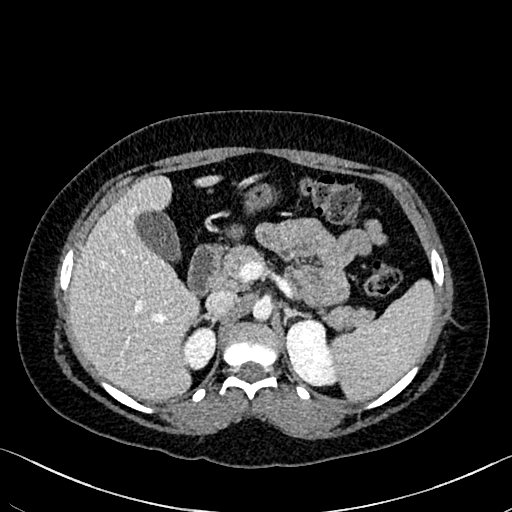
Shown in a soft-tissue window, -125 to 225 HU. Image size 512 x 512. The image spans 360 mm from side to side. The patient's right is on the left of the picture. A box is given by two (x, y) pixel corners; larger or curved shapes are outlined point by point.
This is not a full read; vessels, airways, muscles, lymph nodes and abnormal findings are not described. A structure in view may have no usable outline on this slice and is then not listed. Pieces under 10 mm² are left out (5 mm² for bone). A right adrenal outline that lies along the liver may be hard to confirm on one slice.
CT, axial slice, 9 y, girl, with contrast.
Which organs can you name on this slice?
Vertebral canal, liver, gallbladder, spleen, stomach, pancreas, duodenum, small bowel, large bowel, right adrenal, left adrenal, right kidney and left kidney.
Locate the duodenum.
At (187, 243)-(223, 297).
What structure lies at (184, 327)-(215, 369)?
Right kidney.
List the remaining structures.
- Vertebral canal: (240, 361)-(264, 381)
- Liver: outline (160, 175) (171, 183) (169, 202) (163, 208) (146, 208) (138, 212) (132, 223) (133, 232) (173, 269) (179, 281) (197, 299) (198, 311) (181, 343) (181, 357) (190, 376) (189, 387) (169, 399) (147, 400) (115, 385) (91, 364) (72, 326) (69, 289) (78, 256) (96, 224) (133, 186); (194, 175)-(223, 186)
- Gallbladder: (134, 211)-(181, 261)
- Spleen: outline (421, 279) (430, 282) (434, 294) (431, 327) (421, 353) (400, 379) (377, 396) (360, 402) (350, 400) (338, 380) (330, 344) (340, 334) (353, 332) (379, 319) (392, 303)
- Stomach: (225, 222)-(245, 241); (243, 182)-(273, 215)
- Pancreas: outline (237, 246) (250, 246) (255, 248) (263, 258) (262, 263) (248, 261) (240, 269) (241, 279) (249, 283) (250, 289) (247, 291) (236, 291) (231, 289) (209, 291) (207, 288) (208, 279) (220, 271) (222, 259) (226, 253) (231, 248); (284, 277)-(300, 299); (316, 305)-(375, 331)
- Small bowel: outline (308, 217) (318, 219) (335, 237) (347, 230) (360, 230) (364, 219) (377, 220) (389, 239) (384, 245) (374, 243) (370, 253) (356, 255) (343, 268) (349, 287) (349, 297) (343, 303) (315, 307) (307, 305) (298, 285) (285, 273) (285, 269) (292, 265) (322, 268) (323, 261) (313, 254) (295, 256) (285, 261) (277, 253) (261, 246) (255, 237) (254, 228) (260, 223) (278, 224)
- Large bowel: (298, 173)-(364, 227); (362, 258)-(404, 297)
- Right adrenal: (194, 314)-(216, 328)
- Left adrenal: outline (286, 307) (310, 315) (310, 317) (308, 318) (300, 315) (289, 317) (286, 320) (286, 325) (284, 326) (283, 318) (284, 309)
- Left kidney: (286, 320)-(336, 386)
- Bone: (60, 251)-(72, 289); outline (105, 383) (124, 393) (140, 405) (149, 408) (151, 411) (142, 411) (122, 403) (106, 390) (103, 385); (193, 389)-(204, 401); outline (230, 376) (236, 377) (249, 384) (266, 378) (274, 377) (276, 384) (275, 386) (263, 386) (258, 388) (251, 398) (248, 397) (248, 395) (242, 387) (236, 385) (227, 386) (223, 393) (220, 393) (224, 382); (224, 342)-(275, 366); (296, 386)-(309, 399); outline (414, 368) (416, 368) (416, 371) (411, 380) (404, 388) (383, 403) (373, 407) (368, 407) (371, 403) (385, 393); (431, 250)-(443, 284)
- Body surface (skin): outline (220, 110) (307, 112) (372, 130) (421, 164) (456, 206) (481, 263) (489, 306) (489, 333) (483, 362) (473, 383) (446, 415) (424, 431) (381, 449) (309, 465) (231, 467) (203, 459) (174, 457) (98, 435) (57, 413) (32, 384) (18, 347) (16, 306) (28, 246) (51, 202) (85, 166) (127, 135) (167, 118)